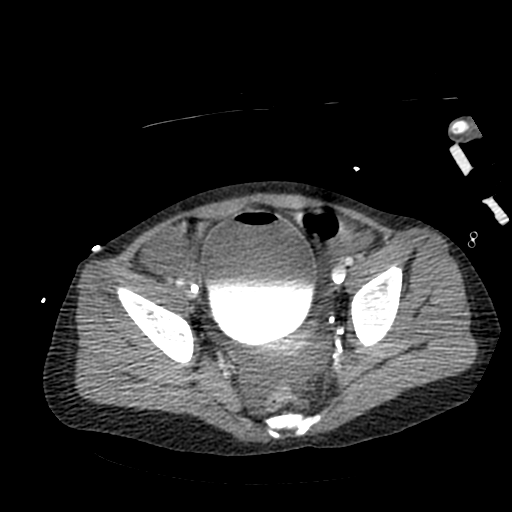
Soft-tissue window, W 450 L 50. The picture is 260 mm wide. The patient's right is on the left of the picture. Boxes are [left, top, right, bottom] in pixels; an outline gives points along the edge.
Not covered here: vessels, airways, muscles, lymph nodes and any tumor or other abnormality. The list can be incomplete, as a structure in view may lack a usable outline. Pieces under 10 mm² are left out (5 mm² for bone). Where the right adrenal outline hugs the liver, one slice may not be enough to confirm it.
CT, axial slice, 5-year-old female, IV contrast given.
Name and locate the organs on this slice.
| Label | Position |
|---|---|
| Large intestine | [182, 216, 202, 235]; [297, 209, 342, 245] |
| Urinary bladder | outline 246,209 274,212 292,224 308,242 316,266 311,304 301,325 290,334 263,344 238,341 221,329 211,310 202,268 202,249 209,232 |
| Rectum | [265, 388, 300, 411] |
| Uterus and cervix | outline 298,331 305,332 306,340 300,347 290,353 264,352 259,348 260,346 273,344 283,340 |
| Skeleton | outline 120,288 131,290 157,306 178,315 187,323 192,333 193,351 192,356 185,364 183,365 181,362 172,359 143,333 123,306 118,294; outline 286,414 299,414 302,420 307,418 313,418 318,415 319,419 310,425 308,429 302,434 298,434 296,432 298,429 296,425 291,427 285,426 280,428 273,428 270,427 266,421 270,418; outline 393,265 401,270 402,275 397,310 385,334 373,345 366,346 359,342 360,340 356,335 351,314 351,303 356,293 364,285 |
| Outer skin contour | outline 264,180 317,186 379,210 413,218 450,238 467,255 497,317 493,348 471,392 458,405 389,435 342,447 311,446 261,455 177,451 117,435 86,431 65,423 46,397 44,364 58,313 82,261 99,246 185,198 222,186 |